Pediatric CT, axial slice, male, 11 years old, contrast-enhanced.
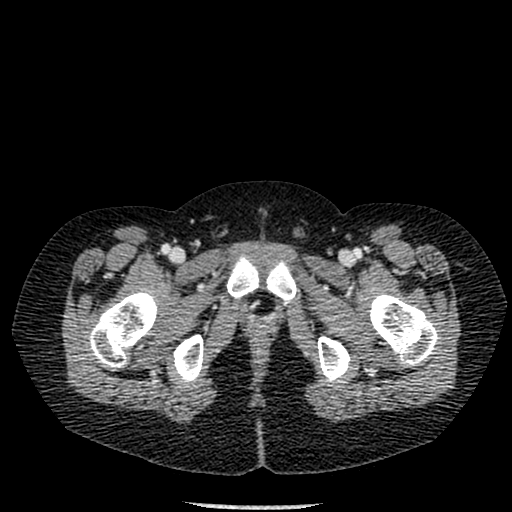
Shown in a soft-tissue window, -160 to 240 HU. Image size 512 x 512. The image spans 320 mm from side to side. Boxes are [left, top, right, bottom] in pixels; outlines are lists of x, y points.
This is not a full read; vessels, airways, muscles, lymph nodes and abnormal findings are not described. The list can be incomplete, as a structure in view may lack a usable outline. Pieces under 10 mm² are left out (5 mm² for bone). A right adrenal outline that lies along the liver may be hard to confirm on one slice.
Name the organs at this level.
Right proximal femur, prostate, rectum and left proximal femur.
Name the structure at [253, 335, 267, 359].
Rectum.
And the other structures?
Right proximal femur: outline 137,293 147,294 153,299 156,306 155,317 144,334 124,350 125,364 122,367 114,368 102,362 95,355 90,344 90,335 102,314 125,298
Prostate: [252, 318, 266, 332]
Left proximal femur: outline 381,295 391,296 421,311 434,328 436,333 435,344 432,350 418,363 404,363 372,323 370,318 371,306 373,301
Other bones: [174, 335, 203, 381]; [227, 258, 258, 296]; [266, 263, 296, 299]; [318, 336, 349, 381]
Skin surface: outline 250,180 299,184 341,208 376,202 426,206 457,221 481,246 503,289 505,310 501,326 477,383 451,420 431,440 386,459 340,471 279,475 259,470 239,475 208,475 162,467 90,441 70,430 47,403 22,359 14,337 13,319 26,276 54,233 74,217 91,210 114,206 175,208 217,186